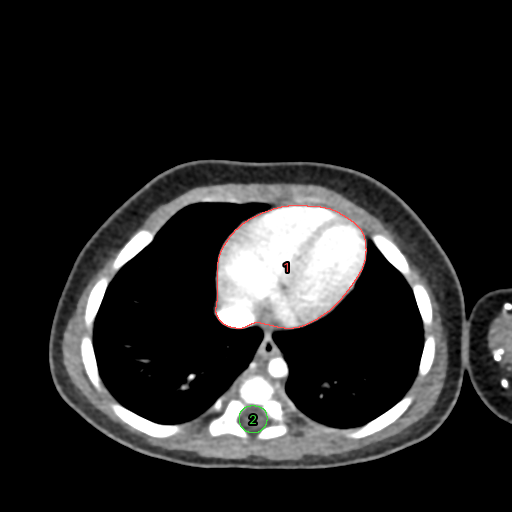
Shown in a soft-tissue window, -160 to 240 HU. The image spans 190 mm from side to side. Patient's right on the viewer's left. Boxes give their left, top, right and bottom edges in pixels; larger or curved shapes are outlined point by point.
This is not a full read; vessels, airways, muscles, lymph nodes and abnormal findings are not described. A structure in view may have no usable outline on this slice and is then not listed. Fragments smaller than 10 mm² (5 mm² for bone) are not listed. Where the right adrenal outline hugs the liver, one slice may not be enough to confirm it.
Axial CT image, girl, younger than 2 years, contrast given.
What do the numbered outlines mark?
1: heart
2: spinal canal
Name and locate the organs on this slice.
Spinal canal: left=239, top=405, right=267, bottom=432
Right lung: outline (200, 203) (265, 206) (241, 220) (219, 246) (212, 270) (210, 307) (223, 326) (232, 330) (257, 328) (261, 332) (261, 340) (246, 367) (207, 408) (185, 421) (159, 423) (123, 405) (106, 386) (94, 350) (94, 324) (106, 290) (122, 267) (149, 245) (174, 215)
Left lung: outline (370, 246) (401, 275) (413, 295) (421, 320) (421, 354) (409, 386) (390, 407) (359, 425) (338, 427) (315, 419) (288, 394) (286, 385) (290, 366) (276, 336) (303, 330) (327, 318) (356, 289) (368, 262) with a hole (324, 379) (337, 379) (338, 382) (319, 400) (317, 386)
Heart: outline (288, 205) (330, 208) (353, 221) (365, 239) (365, 260) (361, 271) (329, 311) (305, 325) (284, 328) (255, 322) (235, 328) (223, 324) (215, 312) (217, 262) (223, 245) (248, 219)
Esophagus: left=254, top=334, right=281, bottom=366
Bones: left=81, top=338, right=98, bottom=386; left=85, top=279, right=106, bottom=324; outline (116, 405) (154, 424) (162, 426) (174, 426) (177, 428) (177, 430) (174, 433) (164, 437) (152, 436) (136, 429) (125, 422) (115, 412) (113, 407); left=114, top=231, right=151, bottom=268; outline (233, 400) (238, 401) (243, 405) (243, 408) (239, 412) (235, 420) (244, 431) (245, 436) (242, 437) (231, 433) (212, 435) (209, 429) (210, 425) (212, 422) (220, 418) (225, 413) (228, 405); outline (254, 377) (261, 377) (273, 389) (270, 398) (279, 403) (280, 405) (282, 412) (280, 420) (269, 415) (261, 404) (246, 402) (241, 396) (240, 390) (243, 384) (247, 380); left=259, top=425, right=285, bottom=438; outline (406, 398) (409, 398) (410, 402) (402, 413) (391, 423) (373, 433) (362, 437) (353, 437) (351, 435) (365, 427); left=374, top=235, right=408, bottom=273; left=414, top=285, right=431, bottom=323; left=420, top=337, right=434, bottom=374
Skin surface: outline (198, 160) (322, 162) (356, 170) (392, 190) (423, 221) (458, 277) (467, 317) (487, 292) (510, 288) (510, 420) (497, 415) (483, 403) (466, 371) (462, 375) (454, 408) (445, 420) (430, 435) (400, 451) (361, 463) (318, 469) (228, 469) (182, 465) (145, 455) (111, 439) (83, 419) (58, 391) (50, 369) (50, 332) (66, 279) (84, 245) (123, 202) (159, 174)